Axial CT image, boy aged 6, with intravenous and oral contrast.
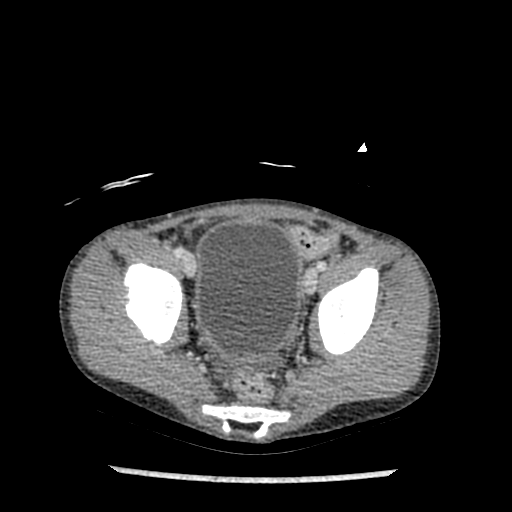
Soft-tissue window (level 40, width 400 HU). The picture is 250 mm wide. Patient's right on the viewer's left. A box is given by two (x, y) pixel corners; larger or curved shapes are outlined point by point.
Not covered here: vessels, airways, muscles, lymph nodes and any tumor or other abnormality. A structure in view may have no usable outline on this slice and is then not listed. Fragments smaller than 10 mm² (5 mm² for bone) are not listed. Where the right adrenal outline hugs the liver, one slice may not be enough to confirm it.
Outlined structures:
- Bladder: outline (252, 221) (277, 226) (291, 241) (300, 269) (299, 300) (291, 333) (278, 351) (260, 359) (235, 360) (212, 351) (198, 331) (195, 317) (198, 243) (211, 228)
- Rectum: (221, 366)-(275, 401)
- Large bowel: (285, 224)-(339, 258)
- Bone: outline (138, 263) (166, 271) (176, 279) (180, 287) (182, 299) (179, 315) (170, 337) (159, 344) (152, 338) (147, 339) (143, 336) (125, 309) (129, 299) (127, 297) (128, 287) (124, 283) (124, 278) (128, 269); outline (205, 405) (216, 407) (219, 406) (225, 408) (230, 406) (258, 407) (277, 412) (287, 412) (289, 413) (289, 416) (286, 421) (272, 422) (268, 425) (264, 435) (256, 437) (254, 434) (264, 423) (262, 421) (239, 421) (237, 419) (221, 418) (210, 413) (204, 413) (202, 407); (224, 423)-(229, 432); outline (369, 267) (375, 269) (378, 276) (377, 295) (371, 323) (352, 348) (341, 354) (331, 353) (325, 348) (320, 334) (319, 305) (328, 292) (352, 280) (364, 268)
- Body surface (skin): outline (236, 198) (277, 198) (314, 206) (393, 236) (421, 259) (433, 282) (439, 305) (439, 356) (429, 385) (417, 399) (384, 417) (336, 431) (254, 445) (217, 439) (169, 421) (109, 393) (82, 373) (68, 352) (60, 326) (60, 290) (68, 265) (76, 253) (95, 236) (118, 224)